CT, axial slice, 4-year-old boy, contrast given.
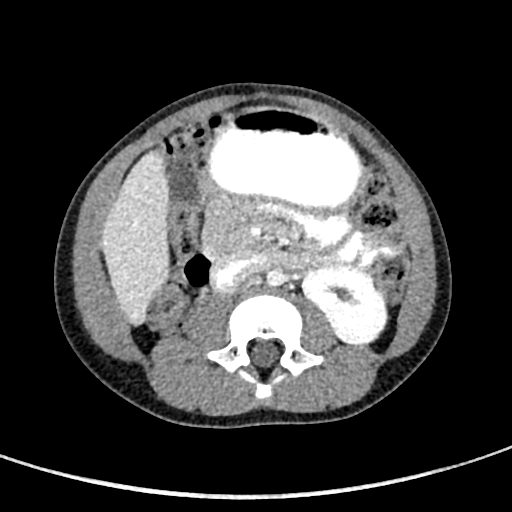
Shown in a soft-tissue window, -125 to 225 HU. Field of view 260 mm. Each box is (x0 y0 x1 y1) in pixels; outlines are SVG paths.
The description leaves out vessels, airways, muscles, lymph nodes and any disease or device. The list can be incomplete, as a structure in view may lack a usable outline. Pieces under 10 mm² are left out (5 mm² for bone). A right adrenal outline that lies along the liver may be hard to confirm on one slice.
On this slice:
[{"structure": "liver", "location": ["outline M151 150L162 156L168 188L163 216L167 269L147 297L143 321L133 325L127 319L114 288L106 259L103 229L127 176L140 158Z"], "area": "20.3 cm²"},
{"structure": "gallbladder", "location": ["(165 159 204 207)"], "area": "3.9 cm²"},
{"structure": "stomach", "location": ["outline M258 105L290 108L309 114L345 138L357 155L361 170L357 189L349 201L336 207L314 209L267 198L233 195L213 182L207 169V157L215 135L226 119Z"], "area": "31.7 cm²"},
{"structure": "pancreas", "location": ["(230 226 252 248)"], "area": "1.0 cm²"},
{"structure": "duodenum", "location": ["outline M267 248H279L283 251L294 253L306 252L310 255V259L307 265L300 271H294L284 266L256 271L247 278L241 289L234 294L222 293L212 287L210 271L218 258L234 251H255Z"], "area": "6.7 cm²"},
{"structure": "small intestine", "location": ["outline M204 170L213 184L230 196L269 200L314 211L347 206L350 220L364 233H386L401 226L406 245L395 255L378 254L363 269L348 263H335L302 275L312 260L309 251H291L288 237L265 233L256 226L244 224L229 235V243L234 249L212 259L203 251L201 243L206 193L198 172Z"], "area": "22.4 cm²"},
{"structure": "large intestine", "location": ["outline M169 207L200 209L203 212L200 245L212 263L208 273L210 292L198 294L192 300L186 312V331L161 336L148 327L145 311L151 292L164 280L169 269L165 225V214Z", "outline M220 111H225L228 115L221 122L209 142L205 167L203 169L197 170L192 162L185 157L172 158L164 162L163 154L157 144L160 138L195 120Z", "outline M361 152L371 155L383 167L395 189L399 203V218L397 225L392 229L379 232L364 231L358 228L350 217L349 207L356 196L363 177L359 156Z", "(365 250 411 306)"], "area": "30.2 cm²"},
{"structure": "left kidney", "location": ["outline M335 265H348L367 275L386 304L384 327L367 343L351 344L342 340L322 310L304 292L303 282L309 273Z"], "area": "11.8 cm²"},
{"structure": "bones", "location": ["outline M264 295L282 298L296 309L301 318L299 345L306 352L321 356L320 363L294 375L280 362L285 352V344L278 337L256 336L250 339L245 348L249 358L248 364L240 365L233 371L208 357L209 352L221 350L231 342L229 322L236 307L249 298Z", "(240 371 254 382)", "(256 384 271 398)"]},
{"structure": "skin surface", "location": ["outline M237 82L310 88L359 112L383 133L414 170L435 206L444 231L451 266V300L437 342L416 370L391 393L364 411L344 419L316 424L224 429L166 421L131 404L98 380L75 354L60 325L54 298L56 245L66 210L84 177L109 148L154 112L194 92Z"]}]